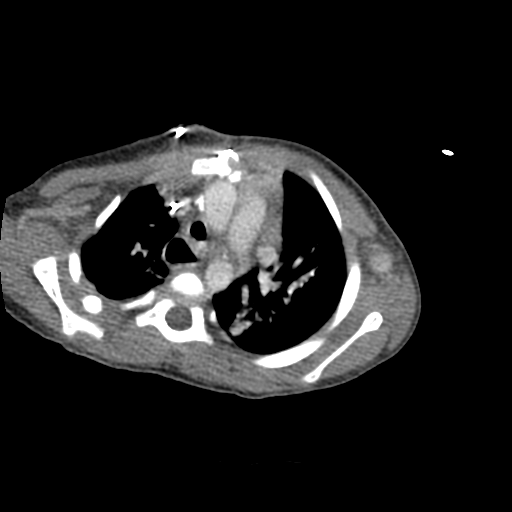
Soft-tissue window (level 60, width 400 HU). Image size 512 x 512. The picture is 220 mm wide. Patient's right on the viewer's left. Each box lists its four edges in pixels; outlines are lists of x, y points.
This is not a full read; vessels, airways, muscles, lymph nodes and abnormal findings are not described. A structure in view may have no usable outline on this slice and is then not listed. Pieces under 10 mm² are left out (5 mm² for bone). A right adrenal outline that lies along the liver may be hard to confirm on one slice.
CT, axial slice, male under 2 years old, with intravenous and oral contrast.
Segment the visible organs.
The spinal canal is at left=166, top=303, right=190, bottom=329. Right lung at outline (147, 185) (155, 187) (168, 215) (177, 223) (175, 236) (186, 244) (194, 259) (169, 262) (165, 259) (164, 248) (160, 256) (167, 273) (161, 282) (134, 296) (107, 297) (86, 276) (82, 247) (131, 191); 14.2 cm². Left lung at outline (288, 172) (302, 179) (319, 195) (333, 220) (343, 249) (345, 280) (334, 310) (314, 332) (284, 349) (257, 353) (244, 349) (234, 340) (252, 324) (249, 286) (246, 283) (240, 286) (235, 317) (227, 328) (218, 321) (213, 299) (252, 270) (256, 271) (255, 279) (262, 296) (284, 287) (285, 283) (276, 278) (276, 272) (283, 249) (284, 177) with a hole (311, 271) (313, 273) (286, 302) (283, 299) (287, 295) (285, 286); 21.0 cm². Esophagus at left=164, top=236, right=201, bottom=265; 1.4 cm². Bones: outline (48, 257) (53, 257) (55, 259) (56, 273) (58, 276) (57, 281) (61, 298) (64, 303) (73, 313) (91, 322) (100, 329) (102, 332) (100, 337) (98, 338) (82, 330) (76, 330) (70, 335) (63, 331) (62, 315) (60, 309) (44, 289) (34, 273) (34, 265) (39, 260); left=69, top=253, right=80, bottom=282; left=82, top=295, right=101, bottom=313; outline (117, 196) (120, 199) (117, 206) (104, 221) (99, 226) (97, 226) (97, 218); left=125, top=291, right=154, bottom=307; outline (163, 299) (169, 299) (173, 303) (173, 305) (165, 313) (164, 319) (170, 328) (177, 331) (190, 328) (192, 325) (191, 308) (200, 308) (203, 317) (203, 327) (210, 342) (201, 340) (175, 342) (166, 338) (155, 326) (151, 324) (139, 326) (136, 322) (136, 318) (150, 310); left=171, top=273, right=203, bottom=295; left=192, top=155, right=229, bottom=175; outline (314, 340) (321, 340) (322, 342) (311, 353) (288, 365) (280, 367) (265, 367) (256, 362) (257, 360) (266, 356) (277, 354); outline (374, 311) (378, 312) (382, 317) (382, 321) (377, 329) (367, 331) (357, 337) (338, 355) (325, 365) (316, 379) (313, 381) (306, 381) (304, 377) (312, 372) (323, 361) (343, 345) (360, 328) (365, 318); outline (312, 174) (320, 180) (334, 201) (340, 216) (340, 228) (337, 225) (318, 190) (312, 177); outline (354, 264) (357, 265) (360, 275) (359, 287) (356, 297) (352, 306) (345, 316) (336, 325) (332, 326) (350, 273) (350, 269). The skin surface is at outline (193, 125) (222, 134) (274, 138) (305, 146) (336, 164) (370, 198) (405, 249) (419, 289) (417, 321) (408, 339) (393, 355) (336, 385) (253, 398) (191, 385) (158, 373) (107, 365) (65, 348) (10, 314) (0, 273) (0, 231) (3, 230) (8, 199) (47, 172) (68, 162) (163, 133) (178, 138) (189, 129) (188, 126).